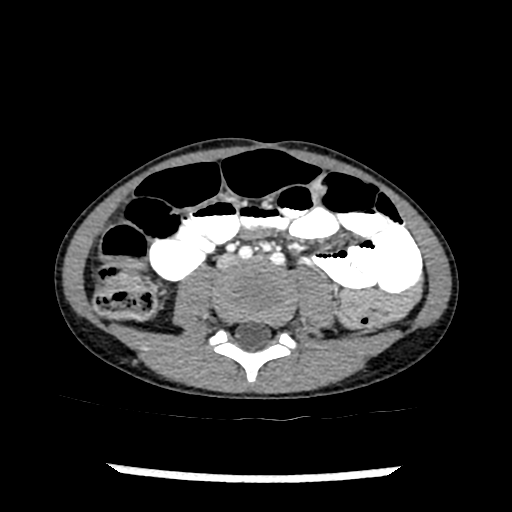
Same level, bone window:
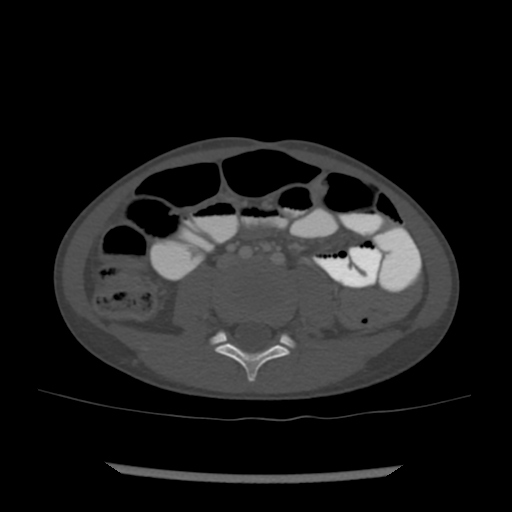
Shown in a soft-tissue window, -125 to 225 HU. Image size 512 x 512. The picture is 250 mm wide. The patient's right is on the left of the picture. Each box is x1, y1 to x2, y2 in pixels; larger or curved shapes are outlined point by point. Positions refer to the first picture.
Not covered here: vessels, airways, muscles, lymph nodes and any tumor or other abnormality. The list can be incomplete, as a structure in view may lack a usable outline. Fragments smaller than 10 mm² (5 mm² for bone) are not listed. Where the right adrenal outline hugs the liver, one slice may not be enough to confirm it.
CT, axial slice, 6 y, male, contrast-enhanced.
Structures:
[{"structure": "small bowel", "location": ["outline [331, 170, 375, 182, 403, 214, 421, 253, 424, 278, 421, 298, 411, 309, 388, 311, 368, 307, 346, 310, 339, 301, 342, 288, 334, 280, 316, 266, 296, 262, 301, 256, 344, 248, 364, 239, 343, 227, 334, 235, 316, 238, 295, 237, 281, 229, 258, 239, 243, 240, 234, 236, 182, 278, 168, 280, 157, 274, 150, 264, 147, 234, 122, 216, 125, 203, 133, 198, 156, 200, 178, 210, 197, 208, 215, 198, 224, 198, 235, 204, 252, 202, 269, 207, 280, 192, 292, 187, 312, 186]"]},
{"structure": "large bowel", "location": ["outline [116, 222, 128, 223, 146, 236, 147, 270, 158, 290, 156, 308, 146, 321, 109, 319, 92, 307, 95, 273, 99, 267, 98, 244, 103, 232]", "outline [260, 147, 284, 150, 321, 166, 324, 171, 310, 185, 292, 185, 261, 199, 248, 199, 222, 189, 215, 197, 199, 205, 177, 208, 160, 199, 131, 196, 136, 185, 157, 169, 212, 160]", "outline [342, 310, 348, 312, 356, 312, 360, 310, 373, 310, 377, 312, 406, 313, 401, 318, 382, 325, 363, 329, 350, 329, 346, 327, 338, 318, 338, 313]"]},
{"structure": "bone", "location": ["outline [220, 331, 223, 331, 226, 334, 227, 341, 229, 343, 233, 344, 244, 352, 252, 354, 261, 352, 273, 345, 278, 344, 282, 334, 286, 334, 295, 345, 292, 348, 288, 348, 290, 352, 287, 355, 273, 358, 264, 362, 258, 368, 255, 379, 253, 381, 249, 381, 246, 370, 239, 362, 214, 350, 217, 345, 211, 344, 210, 339]"]},
{"structure": "body surface (skin)", "location": ["outline [230, 136, 261, 141, 300, 139, 304, 143, 329, 148, 366, 167, 425, 212, 445, 239, 457, 272, 457, 299, 453, 315, 440, 340, 425, 356, 391, 377, 342, 393, 301, 399, 229, 399, 186, 394, 153, 385, 110, 365, 78, 340, 62, 315, 55, 289, 56, 259, 71, 225, 99, 195, 126, 176, 185, 146]"]}]